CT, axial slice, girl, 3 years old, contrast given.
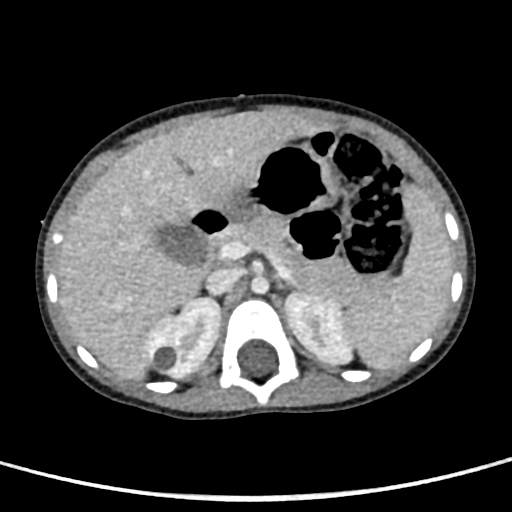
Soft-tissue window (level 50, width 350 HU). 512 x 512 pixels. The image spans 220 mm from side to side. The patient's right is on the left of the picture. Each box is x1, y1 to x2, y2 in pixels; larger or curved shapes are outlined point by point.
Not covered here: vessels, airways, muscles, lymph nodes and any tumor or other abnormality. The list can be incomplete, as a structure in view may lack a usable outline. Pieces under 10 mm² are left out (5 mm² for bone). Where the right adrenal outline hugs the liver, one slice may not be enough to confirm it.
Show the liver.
Outline [248, 112, 299, 116, 333, 128, 301, 135, 271, 148, 255, 167, 250, 183, 237, 189, 222, 206, 203, 205, 186, 221, 157, 221, 146, 228, 144, 235, 148, 245, 165, 260, 191, 268, 199, 289, 188, 300, 158, 318, 145, 332, 140, 347, 140, 361, 145, 374, 139, 379, 123, 377, 102, 363, 83, 344, 62, 310, 59, 265, 74, 215, 100, 177, 140, 144, 184, 126].
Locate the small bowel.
Outline [323, 204, 334, 208, 343, 222, 343, 231, 337, 253, 328, 259, 307, 261, 288, 252, 283, 244, 283, 240, 286, 237, 287, 220].
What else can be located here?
- Right kidney: outline [200, 297, 214, 300, 219, 305, 221, 314, 215, 341, 203, 363, 192, 373, 180, 378, 165, 375, 143, 363, 142, 350, 150, 328, 164, 316, 177, 315, 188, 302]
- Gallbladder: outline [162, 222, 186, 224, 206, 235, 211, 244, 208, 258, 199, 264, 181, 264, 171, 261, 158, 253, 148, 241, 147, 232, 152, 225]
- Duodenum: outline [205, 207, 219, 208, 230, 219, 229, 227, 225, 231, 214, 237, 210, 237, 190, 222, 190, 218, 192, 215, 198, 210]; x1=194 y1=253 x2=214 y2=281
- Stomach: outline [290, 145, 305, 148, 322, 161, 335, 182, 335, 196, 329, 201, 289, 216, 265, 211, 258, 211, 242, 219, 231, 216, 226, 209, 228, 201, 253, 182, 264, 157, 275, 148]
- Pancreas: outline [259, 216, 273, 216, 282, 222, 285, 228, 282, 247, 287, 253, 304, 262, 317, 263, 339, 258, 354, 275, 365, 278, 385, 274, 391, 278, 392, 285, 373, 299, 355, 305, 344, 305, 331, 297, 299, 288, 288, 268, 273, 251, 259, 250, 244, 241, 228, 238, 239, 224]
- Vertebral canal: outline [251, 341, 262, 341, 273, 348, 276, 355, 276, 360, 269, 371, 262, 374, 253, 374, 246, 371, 240, 365, 240, 350, 246, 343]
- Left kidney: outline [293, 294, 321, 296, 337, 303, 341, 310, 345, 334, 352, 350, 352, 357, 349, 361, 340, 364, 325, 362, 298, 340, 289, 325, 285, 308, 286, 300]
- Large bowel: outline [322, 131, 360, 134, 377, 145, 405, 172, 401, 186, 404, 245, 396, 264, 387, 271, 361, 276, 350, 268, 344, 258, 341, 242, 350, 222, 349, 208, 355, 193, 336, 169, 309, 146, 310, 137]
- Spleen: outline [408, 183, 424, 191, 443, 225, 451, 254, 449, 296, 438, 322, 415, 347, 393, 367, 375, 369, 364, 363, 348, 337, 344, 313, 348, 308, 371, 302, 396, 286, 402, 278, 404, 259, 412, 238, 403, 196, 404, 186]
- Bone: x1=47 y1=275 x2=57 y2=301; x1=78 y1=346 x2=96 y2=367; x1=147 y1=382 x2=175 y2=392; outline [250, 300, 264, 302, 277, 315, 292, 351, 297, 371, 294, 378, 274, 388, 264, 403, 240, 385, 232, 383, 223, 387, 221, 384, 224, 371, 224, 346, 230, 318, 238, 306] with a hole [252, 337, 261, 337, 270, 342, 276, 348, 280, 359, 280, 372, 261, 387, 239, 376, 240, 369, 236, 360, 238, 348]; x1=342 y1=371 x2=369 y2=381; x1=410 y1=339 x2=431 y2=361; x1=446 y1=214 x2=458 y2=239; x1=451 y1=273 x2=462 y2=300
- Body surface (skin): outline [262, 92, 317, 96, 359, 106, 405, 130, 433, 156, 463, 203, 475, 247, 475, 288, 461, 332, 449, 351, 412, 383, 374, 401, 339, 411, 263, 413, 192, 421, 152, 413, 101, 395, 69, 369, 52, 344, 42, 320, 35, 281, 35, 258, 40, 228, 48, 207, 81, 158, 104, 137, 131, 120, 180, 102]